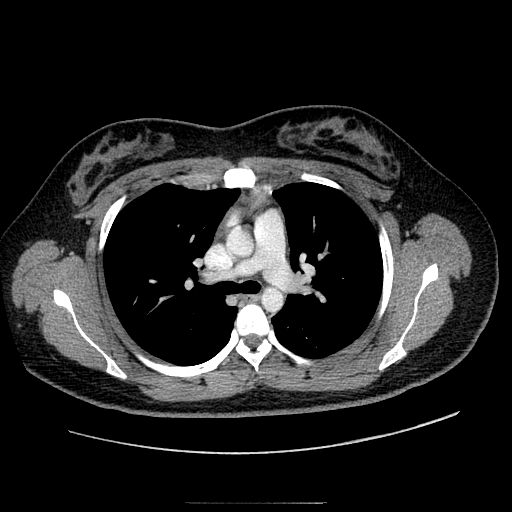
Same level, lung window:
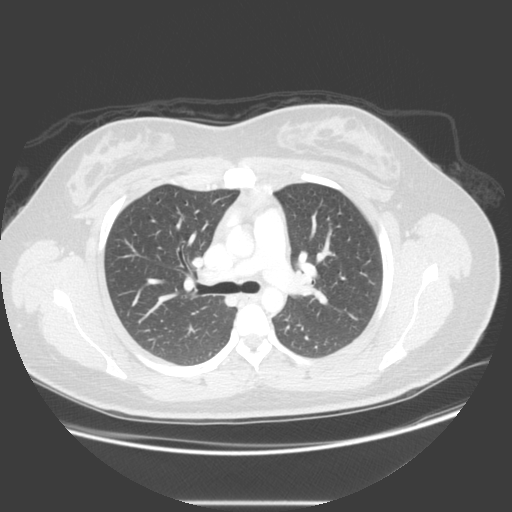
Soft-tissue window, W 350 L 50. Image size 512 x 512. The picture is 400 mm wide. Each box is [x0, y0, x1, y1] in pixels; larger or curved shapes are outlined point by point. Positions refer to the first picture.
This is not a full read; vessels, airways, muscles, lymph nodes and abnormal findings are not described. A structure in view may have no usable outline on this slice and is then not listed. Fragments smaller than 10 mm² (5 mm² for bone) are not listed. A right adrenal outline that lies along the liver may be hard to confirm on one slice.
Axial CT image, female aged 16, with intravenous and oral contrast.
Structures:
- Right breast: outline 142,118 204,126 213,132 215,148 207,155 173,158 140,166 111,181 78,209 70,212 56,209 50,202 48,186 51,174 63,156 83,138 107,124; about 49.5 cm² on this slice
- Right lung: outline 163,184 200,192 223,188 239,193 219,220 209,246 201,256 191,261 195,275 190,273 185,278 183,288 189,292 196,288 197,283 212,286 219,282 250,282 251,291 223,294 225,304 236,308 229,338 213,356 192,365 167,361 138,344 116,313 104,273 104,248 116,217 131,202 with a hole 193,233 196,237 189,244 187,241 with a hole 150,277 160,281 149,284 147,280 with a hole 168,293 175,295 149,314 147,312 157,299; about 105.4 cm² on this slice
- Esophagus: [242, 295, 259, 302]
- Spinal canal: [244, 334, 261, 347]
- Left breast: outline 312,105 355,108 398,134 407,142 415,158 415,170 410,181 395,187 342,163 306,156 261,153 246,145 244,130 253,119 278,110; about 52.5 cm² on this slice
- Left lung: outline 302,182 328,186 344,194 371,225 381,255 381,291 371,318 350,343 321,357 305,357 290,350 279,341 272,322 289,296 312,295 322,304 328,300 312,282 316,277 316,267 307,260 308,255 304,251 299,253 296,267 292,266 286,217 274,196 277,190 with a hole 314,214 316,230 312,234 311,217 with a hole 328,236 332,253 319,262 317,253; about 79.9 cm² on this slice
- Skeleton: outline 55,289 62,291 69,298 73,314 81,330 115,363 123,372 125,377 113,375 107,371 108,362 104,356 79,332 74,322 74,317 72,314 65,307 59,306 54,301 53,292; outline 122,198 123,202 111,223 103,244 100,246 100,231 104,217 110,207; outline 233,330 237,332 237,340 241,340 249,349 251,354 255,354 258,351 258,347 264,340 267,340 269,343 271,342 269,339 269,333 271,331 282,349 280,350 272,344 269,351 259,362 256,370 254,366 241,355 234,346 212,370 202,372 194,376 168,375 148,365 145,361 147,360 154,364 169,367 187,367 202,364 213,358 227,345 230,341; [224, 168, 255, 187]; [236, 304, 269, 335]; outline 304,173 313,174 320,179 325,178 334,182 338,186 335,187 313,180 304,179 302,177; outline 433,264 437,266 438,276 428,283 419,294 417,299 417,311 415,313 413,323 402,341 401,346 405,354 380,369 379,366 384,356 399,341 402,333 411,321 414,314 414,300 420,290 423,273 428,267; outline 382,229 385,232 391,249 393,262 393,276 390,295 385,308 381,312 384,285 384,263 380,247 380,237 383,234
- Outer skin contour: outline 315,104 357,108 386,124 469,196 487,220 497,248 497,291 489,318 463,359 435,379 382,401 310,413 228,419 148,417 105,409 72,397 29,371 14,338 2,296 0,239 71,147 95,130 122,120 166,118 220,127 276,110